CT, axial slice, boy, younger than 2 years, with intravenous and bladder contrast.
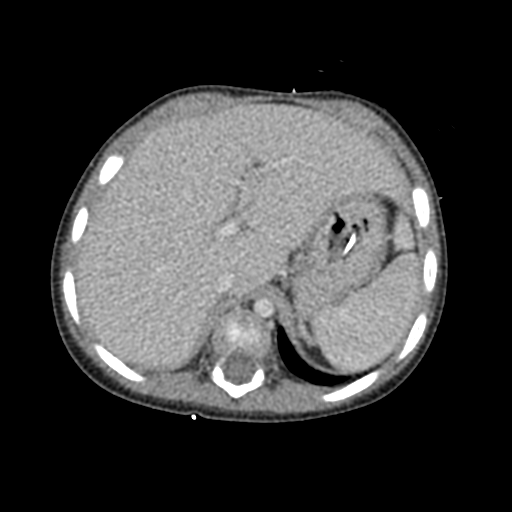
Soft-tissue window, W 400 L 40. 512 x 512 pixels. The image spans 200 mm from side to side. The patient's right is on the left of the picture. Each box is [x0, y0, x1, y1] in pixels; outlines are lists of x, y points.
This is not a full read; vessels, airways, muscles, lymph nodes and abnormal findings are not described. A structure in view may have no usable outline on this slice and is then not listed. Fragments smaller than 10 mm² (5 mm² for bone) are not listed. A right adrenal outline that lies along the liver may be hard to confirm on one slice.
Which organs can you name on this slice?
Liver, spinal canal, left lung, pancreas, stomach, left adrenal gland and spleen.
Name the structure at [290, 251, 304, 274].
Pancreas.
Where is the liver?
Outline 266,103 310,108 367,135 397,172 411,214 376,191 358,189 341,195 268,280 250,291 225,295 215,302 193,350 182,362 161,370 127,363 92,334 84,322 77,297 80,247 99,199 135,144 154,128 198,112.
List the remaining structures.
Spinal canal: [222, 352, 255, 383]
Left lung: outline 280,329 285,333 297,354 308,365 320,372 333,376 338,376 342,379 329,385 322,385 307,381 291,372 282,360 278,350 278,332
Stomach: outline 356,192 371,194 383,205 387,222 385,259 364,283 305,319 294,304 294,279 306,258 304,243 335,203
Left adrenal gland: [296, 319, 314, 347]
Spleen: outline 397,210 409,218 414,239 414,248 410,251 417,256 417,297 411,319 399,342 386,355 361,369 342,371 321,350 310,322 317,313 372,281 403,252 393,247
Bones: [63, 272, 78, 321]; [72, 208, 87, 241]; outline 96,346 101,346 117,358 125,366 139,375 142,379 139,381 131,380 112,368 102,359 97,352; [99, 156, 122, 183]; outline 216,366 219,367 222,371 223,378 227,382 234,385 239,386 242,384 249,383 252,380 254,374 259,369 263,372 263,379 261,383 254,389 247,391 238,397 234,397 213,380 212,373; outline 374,372 377,373 375,379 362,390 343,399 337,399 334,401 327,401 324,399 323,397 327,394 340,390 364,376; [399, 314, 425, 358]; [413, 188, 429, 226]; [424, 251, 436, 290]
Skin surface: outline 194,85 243,85 284,91 331,89 358,94 387,109 402,124 420,152 431,175 442,214 446,242 444,302 424,355 415,368 381,398 352,410 305,420 238,422 203,419 158,410 112,394 95,383 71,357 55,319 51,295 53,248 69,198 93,156 114,131 162,95